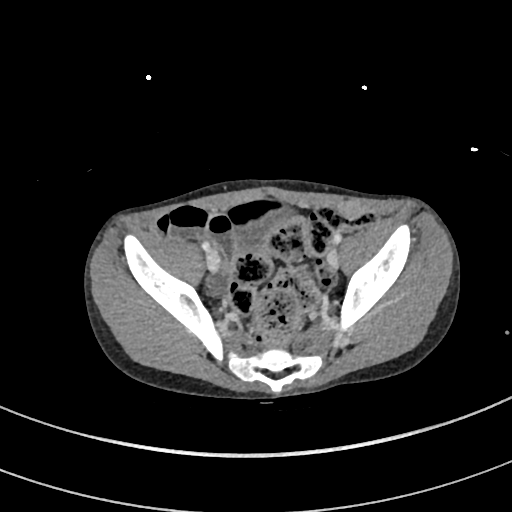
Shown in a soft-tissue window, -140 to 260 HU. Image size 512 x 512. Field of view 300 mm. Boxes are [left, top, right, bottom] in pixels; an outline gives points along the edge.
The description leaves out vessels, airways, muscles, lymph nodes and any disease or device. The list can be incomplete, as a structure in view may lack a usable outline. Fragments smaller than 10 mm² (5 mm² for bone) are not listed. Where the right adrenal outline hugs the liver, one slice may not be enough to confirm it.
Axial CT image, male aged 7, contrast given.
Structures:
Small bowel: outline 183,204 222,213 233,227 235,251 226,291 223,294 215,295 206,286 206,278 213,274 221,263 220,253 210,241 187,238 163,243 154,233 155,220 164,212; [337, 202, 366, 213]; area 12.4 cm². The large bowel is at outline 258,198 278,200 284,202 285,205 280,209 270,210 257,221 252,221 241,226 235,226 228,217 227,210 241,202; outline 321,205 333,206 348,215 374,212 380,219 366,227 342,229 331,237 324,259 336,272 337,280 331,287 321,290 318,305 305,313 293,329 256,327 253,315 237,313 228,298 234,259 243,252 262,250 276,227 296,216 305,216; area 36.9 cm². Bladder at outline 285,207 293,209 295,211 295,214 276,225 271,230 262,248 249,249 244,251 238,251 236,249 236,228 244,227 254,222 258,222 270,212 276,212; area 4.3 cm². Rectum at [254, 330, 292, 347]; area 1.9 cm². Bone at outline 129,235 141,244 163,270 195,290 221,342 222,358 220,360 193,332 138,283 131,272 125,253 124,240; outline 270,350 281,350 286,352 292,359 318,356 321,359 321,364 312,375 303,379 298,377 294,378 290,383 284,384 279,391 274,391 268,384 257,379 252,381 244,380 230,368 230,354 234,354 238,358 247,359 256,357 259,359 264,353 with a hole 295,363 299,363 302,366 301,370 279,380 267,378 258,372 256,373 252,369 256,365 271,370 280,370; outline 402,225 407,226 410,241 407,257 401,271 382,296 360,318 347,328 342,329 341,308 351,277 383,247 390,236. Body surface (skin) at outline 239,179 312,181 373,194 406,195 427,204 449,230 459,259 457,307 444,337 418,364 393,377 343,385 274,403 173,393 140,383 122,372 100,347 86,309 84,270 98,231 110,217 127,208 171,200 210,184.